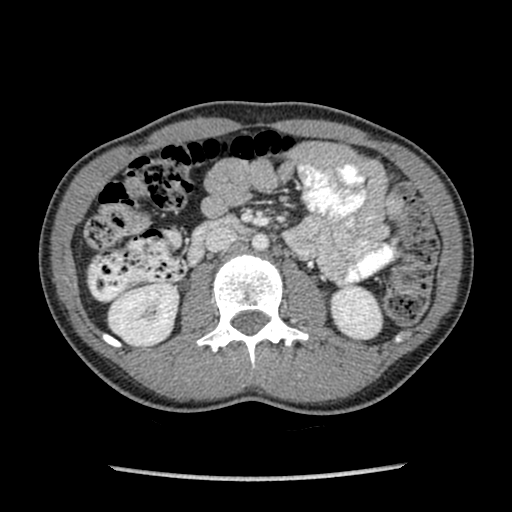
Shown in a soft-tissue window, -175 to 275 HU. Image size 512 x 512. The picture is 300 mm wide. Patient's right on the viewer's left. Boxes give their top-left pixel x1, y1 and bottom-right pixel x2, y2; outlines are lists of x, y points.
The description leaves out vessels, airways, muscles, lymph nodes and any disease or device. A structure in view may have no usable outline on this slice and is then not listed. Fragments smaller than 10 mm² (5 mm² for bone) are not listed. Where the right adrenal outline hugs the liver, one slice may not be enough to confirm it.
Axial CT, 12 y, boy, with intravenous and oral contrast.
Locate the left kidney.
At x1=330 y1=286 x2=382 y2=339.
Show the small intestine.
Outline [305, 140, 344, 144, 379, 161, 387, 174, 388, 192, 398, 195, 404, 203, 396, 219, 385, 220, 392, 235, 401, 238, 399, 256, 375, 273, 341, 288, 322, 274, 314, 259, 298, 259, 280, 234, 308, 214, 301, 200, 302, 183, 296, 171, 275, 189, 252, 189, 249, 200, 217, 217, 205, 216, 200, 207, 201, 200, 209, 194, 203, 185, 204, 176, 218, 160, 232, 157, 253, 162, 263, 156, 279, 156].
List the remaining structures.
- Spinal canal: x1=232 y1=310 x2=268 y2=336
- Duodenum: outline [230, 213, 233, 213, 243, 225, 255, 230, 255, 233, 250, 236, 241, 236, 233, 228, 228, 226, 213, 227, 206, 233, 204, 237, 205, 252, 203, 258, 195, 265, 190, 266, 187, 262, 187, 254, 194, 228, 204, 221, 214, 220]
- Large intestine: outline [261, 129, 287, 134, 295, 143, 278, 154, 264, 154, 252, 160, 223, 155, 191, 168, 188, 175, 195, 182, 196, 191, 187, 197, 179, 213, 154, 207, 143, 199, 138, 201, 151, 215, 153, 224, 172, 227, 180, 234, 181, 245, 173, 254, 181, 257, 188, 267, 180, 279, 176, 282, 145, 283, 124, 289, 109, 301, 97, 300, 90, 293, 86, 281, 87, 262, 96, 251, 84, 240, 83, 227, 97, 207, 96, 196, 101, 187, 110, 179, 121, 178, 128, 163, 138, 154, 154, 158, 167, 144, 184, 144, 207, 137, 221, 139]; outline [399, 182, 409, 182, 419, 192, 440, 246, 427, 308, 420, 320, 410, 327, 396, 325, 383, 306, 390, 270, 403, 250, 403, 239, 397, 221, 406, 204, 392, 189]
- Right kidney: outline [154, 283, 171, 283, 177, 289, 178, 305, 173, 328, 164, 340, 155, 345, 131, 346, 109, 328, 108, 310, 113, 301, 122, 293]
- Bones: x1=103 y1=334 x2=120 y2=346; outline [244, 254, 265, 260, 277, 270, 282, 290, 278, 317, 289, 328, 308, 336, 304, 340, 293, 339, 289, 345, 286, 345, 283, 337, 276, 343, 267, 338, 262, 339, 255, 344, 253, 363, 243, 340, 231, 340, 224, 346, 218, 346, 215, 351, 209, 344, 197, 343, 213, 331, 220, 320, 214, 295, 217, 273, 232, 258] with a hole [246, 309, 259, 309, 271, 317, 252, 336, 242, 334, 229, 322, 237, 312]
- Skin surface: outline [220, 100, 307, 102, 355, 114, 417, 145, 444, 171, 455, 187, 467, 214, 473, 242, 473, 273, 467, 300, 455, 325, 439, 346, 406, 381, 381, 400, 356, 411, 334, 415, 307, 415, 254, 401, 191, 413, 155, 409, 130, 399, 106, 383, 76, 353, 57, 326, 42, 289, 38, 248, 48, 205, 66, 172, 88, 152, 106, 142, 176, 110]